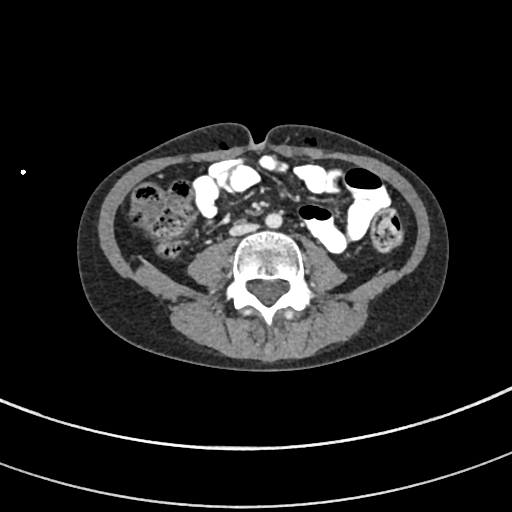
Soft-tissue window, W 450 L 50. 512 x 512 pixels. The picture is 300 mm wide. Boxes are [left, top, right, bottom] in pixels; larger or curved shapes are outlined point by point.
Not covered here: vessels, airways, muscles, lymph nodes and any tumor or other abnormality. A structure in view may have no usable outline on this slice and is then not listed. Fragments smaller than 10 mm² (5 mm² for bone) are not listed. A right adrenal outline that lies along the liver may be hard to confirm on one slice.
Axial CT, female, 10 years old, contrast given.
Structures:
Large intestine at outline 176,179 185,179 191,183 194,192 191,205 197,219 182,235 183,247 179,253 172,258 163,259 153,250 149,236 144,231 130,226 127,216 132,191 137,185 152,181 166,190; [370, 208, 404, 253]; 17.5 cm². Small intestine at outline 237,157 244,158 246,163 259,174 261,180 236,194 229,194 222,189 219,197 215,200 217,214 213,218 204,217 194,203 195,191 192,186 193,180 198,176 206,174 208,172 207,168 211,164; [258, 155, 289, 173]; outline 301,164 318,164 326,170 331,167 345,170 353,166 369,169 381,177 391,204 373,215 361,238 349,243 341,253 332,253 312,235 298,217 297,209 305,203 327,206 333,211 334,225 344,231 346,211 353,197 341,184 338,193 311,193 304,181 292,171 294,166; 26.5 cm². Bones: outline 261,232 282,234 295,244 301,255 303,280 309,291 309,299 302,309 290,306 280,308 273,314 270,322 251,305 235,307 233,299 228,295 228,288 234,280 233,263 239,245 247,237 with a hole 257,277 285,279 289,282 290,289 271,307 266,307 245,288 245,283 249,279. Skin surface at outline 225,122 242,126 257,144 273,129 288,124 336,132 390,156 423,181 441,209 447,229 449,257 445,280 433,308 408,333 366,353 326,365 292,371 237,371 188,363 137,347 119,337 94,312 82,286 76,255 80,219 92,193 117,168 155,146 191,130.